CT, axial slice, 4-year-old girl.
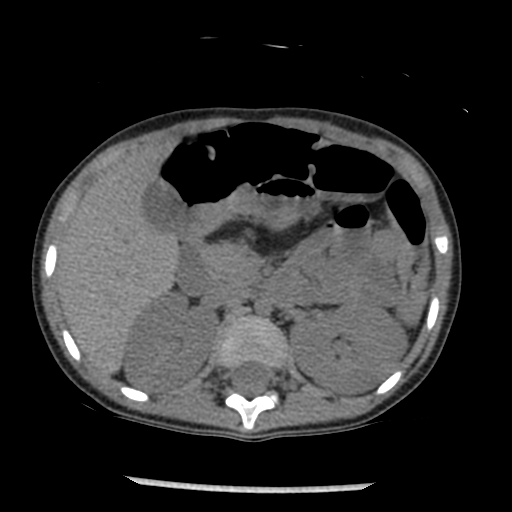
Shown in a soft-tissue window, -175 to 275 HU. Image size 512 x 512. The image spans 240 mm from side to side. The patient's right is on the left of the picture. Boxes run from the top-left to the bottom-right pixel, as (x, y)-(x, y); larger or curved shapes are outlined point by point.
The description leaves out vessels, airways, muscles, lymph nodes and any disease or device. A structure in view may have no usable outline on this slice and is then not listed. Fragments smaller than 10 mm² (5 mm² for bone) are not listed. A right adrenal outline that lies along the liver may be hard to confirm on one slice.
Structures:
Spinal canal at (230, 361)-(271, 396). Liver at outline (172, 139) (176, 142) (139, 192) (138, 210) (152, 232) (176, 239) (173, 278) (167, 287) (134, 314) (118, 369) (104, 373) (90, 359) (66, 317) (56, 275) (60, 243) (85, 192) (99, 177) (131, 152). Gallbladder: (140, 177)-(185, 234). The pancreas is at (204, 243)-(262, 290). Duodenum: (176, 241)-(217, 296); (261, 278)-(279, 290). Small intestine: outline (275, 179) (306, 183) (316, 192) (334, 198) (380, 197) (383, 200) (384, 211) (400, 241) (394, 267) (401, 297) (410, 299) (429, 276) (426, 305) (415, 328) (405, 326) (393, 311) (377, 303) (340, 300) (300, 305) (294, 301) (274, 272) (293, 245) (327, 222) (323, 214) (276, 232) (236, 218) (207, 237) (178, 238) (193, 209) (219, 204) (244, 186) (252, 190). The large intestine is at outline (252, 120) (285, 124) (356, 144) (380, 156) (408, 178) (423, 199) (429, 223) (426, 236) (429, 265) (411, 295) (404, 296) (398, 274) (397, 259) (402, 236) (382, 194) (332, 195) (319, 191) (308, 181) (280, 176) (254, 187) (243, 184) (220, 201) (201, 203) (188, 209) (178, 192) (158, 175) (161, 164) (179, 163) (167, 159) (180, 141) (190, 138) (203, 141) (200, 136) (203, 133). Right kidney at outline (169, 291) (181, 292) (193, 302) (212, 309) (217, 317) (217, 328) (207, 358) (187, 382) (170, 391) (144, 391) (128, 382) (123, 366) (124, 352) (136, 316). The left kidney is at outline (343, 302) (386, 310) (399, 321) (406, 335) (405, 348) (397, 367) (381, 383) (358, 394) (335, 393) (314, 382) (296, 365) (291, 347) (290, 328) (294, 322) (328, 311). Bones: (45, 246)-(56, 275); (63, 331)-(79, 359); (121, 387)-(147, 401); outline (234, 393) (241, 396) (249, 402) (261, 396) (275, 396) (275, 401) (272, 407) (262, 410) (257, 415) (252, 427) (247, 428) (244, 426) (240, 413) (235, 408) (229, 406) (226, 403) (226, 399); (378, 372)-(400, 393); (427, 298)-(438, 328); (435, 237)-(447, 252). The skin surface is at outline (190, 108) (235, 108) (243, 111) (313, 108) (353, 116) (380, 126) (406, 142) (429, 165) (441, 183) (455, 217) (461, 250) (461, 287) (457, 308) (441, 352) (429, 372) (408, 395) (376, 419) (346, 431) (263, 441) (182, 433) (111, 413) (83, 393) (56, 362) (42, 334) (32, 297) (34, 240) (50, 197) (82, 160) (113, 134) (147, 118).